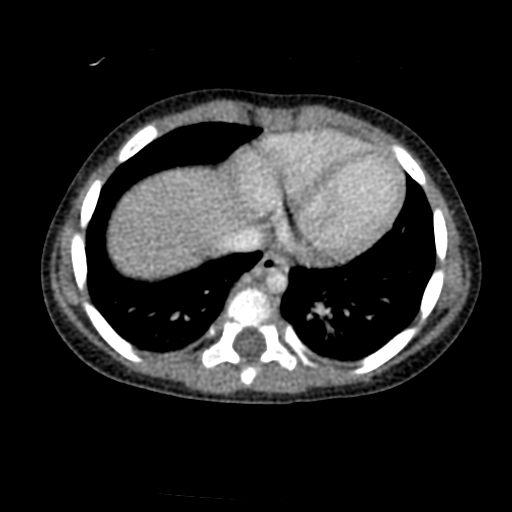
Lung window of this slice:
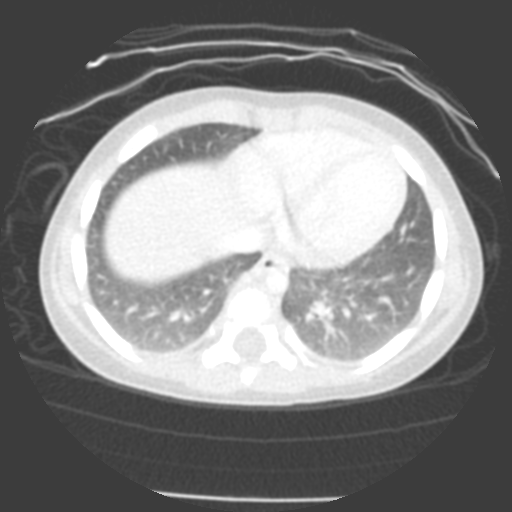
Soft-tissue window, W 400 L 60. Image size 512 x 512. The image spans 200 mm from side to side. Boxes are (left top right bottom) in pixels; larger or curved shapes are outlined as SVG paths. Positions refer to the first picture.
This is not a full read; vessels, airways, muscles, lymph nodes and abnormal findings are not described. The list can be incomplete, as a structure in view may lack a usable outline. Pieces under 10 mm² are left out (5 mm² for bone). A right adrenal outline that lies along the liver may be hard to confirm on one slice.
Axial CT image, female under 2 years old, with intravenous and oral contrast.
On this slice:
Right lung: outline M208 122L237 124L252 127L258 132L220 159L158 169L124 189L105 221V257L117 276L146 286L167 282L235 254L257 253L259 258L229 284L219 312L199 335L187 336L179 330L180 323L192 319L189 312L180 307L171 312L151 336H130L107 319L90 293L87 238L100 194L116 170L146 146L180 128Z
Liver: outline M188 168L220 169L225 173L229 200L244 226L221 237L219 244L226 251L182 271L151 278L122 272L115 265L108 246V229L116 206L140 182Z
Heart: outline M316 127L342 130L379 146L396 160L404 176L403 200L389 228L356 255L330 265L300 263L261 241L238 213L229 186L230 162L243 146L275 132Z
Spinal canal: outline M246 329H254L258 331L262 335L264 340L263 350L253 357H246L240 355L234 348V341L237 335L241 331Z
Esophagus: (256 256 281 275)
Left lung: outline M409 177L421 188L429 205L435 247L433 269L416 313L385 342L358 357L342 358L315 350L301 339L281 312L282 297L289 285L291 270L340 267L370 249L392 228L404 204Z with a hole M320 300L331 308L332 314L324 322L309 315L312 305Z
Bones: (71 235 86 287); (81 180 100 226); outline M86 304L96 310L114 332L130 346L131 351L139 359V361H134L123 356L107 342L93 324L86 310Z; (119 126 156 160); outline M248 289L256 290L264 297L265 300L263 305L268 311L267 315L257 325L243 326L234 336L231 346L239 358L237 362L222 361L210 367L205 366L202 361L204 352L220 340L224 331V325L227 322L232 323L235 321V319L228 314L232 301L238 294Z; (241 367 255 384); outline M271 325L275 328L277 332L278 342L291 356L295 358L296 362L292 369L283 366L276 359L267 362L261 360V356L267 349V345L266 338L260 330V327Z; outline M289 326L303 347L301 353L308 361V363H305L302 360L298 353L285 339L286 329Z; outline M410 329L414 330L413 334L404 346L394 355L377 367L367 372L356 373V370L364 365L363 361L367 357L381 349L397 335Z; (394 146 425 184); (421 271 443 317); (434 210 447 259)
Skin surface: outline M212 88L319 93L355 100L395 117L418 134L436 154L455 185L473 226L480 253L481 279L475 304L464 327L428 367L399 385L362 396L288 404L220 403L176 397L116 381L91 368L67 346L46 308L41 284V258L48 228L70 182L95 147L134 113L169 96Z